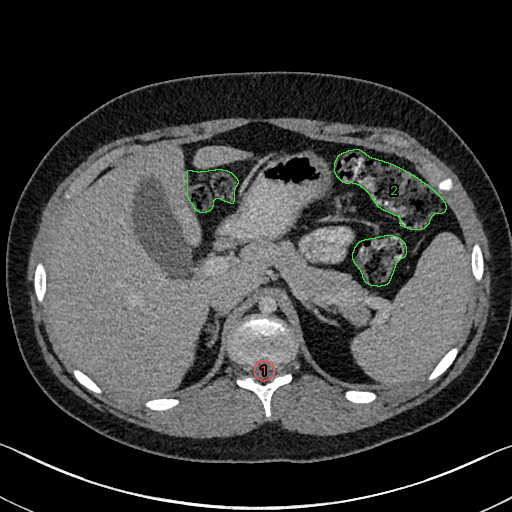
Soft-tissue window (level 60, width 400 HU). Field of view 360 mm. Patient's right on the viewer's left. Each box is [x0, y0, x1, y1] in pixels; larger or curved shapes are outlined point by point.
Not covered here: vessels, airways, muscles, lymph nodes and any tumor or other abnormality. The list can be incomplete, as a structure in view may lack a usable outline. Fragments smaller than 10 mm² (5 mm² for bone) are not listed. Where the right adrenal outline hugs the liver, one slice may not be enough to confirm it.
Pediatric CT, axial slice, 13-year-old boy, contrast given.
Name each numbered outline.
1: spinal canal
2: large intestine
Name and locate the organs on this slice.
[{"structure": "spinal canal", "location": ["outline 261,360 269,361 274,368 273,376 264,381 258,379 254,374 255,366"]},
{"structure": "liver", "location": ["outline 161,145 174,145 182,150 185,197 201,223 199,244 188,244 160,178 150,171 137,178 131,206 133,229 144,252 167,279 184,280 199,275 213,277 227,272 233,267 238,252 257,241 274,244 279,249 280,261 264,269 256,288 229,313 209,306 191,364 174,389 153,396 126,396 104,388 87,373 74,367 59,350 45,315 48,266 58,225 75,200 125,159", "outline 208,145 230,146 233,148 251,152 256,155 252,159 242,159 208,169 198,169 194,166 194,155 199,148"]},
{"structure": "gallbladder", "location": ["outline 146,173 153,174 159,180 173,219 181,231 184,243 190,249 193,261 193,275 190,277 166,276 160,265 145,251 138,238 133,220 133,200 136,184"]},
{"structure": "spleen", "location": ["outline 445,232 459,238 471,269 471,295 461,335 425,377 399,384 376,381 355,361 350,342 387,319 396,296 414,275 422,254 437,235"]},
{"structure": "stomach", "location": ["outline 295,152 311,152 328,162 332,177 330,200 311,201 295,226 277,240 255,239 241,245 233,237 215,235 218,225 236,210 259,170 274,158"]},
{"structure": "pancreas", "location": ["outline 283,239 287,239 293,244 305,263 350,274 364,287 365,293 362,296 340,298 307,298 292,293 276,269 282,261 282,252 277,242", "outline 353,303 364,303 371,311 371,319 365,327 354,327 343,316 337,313 333,313 330,309 330,306 334,305 345,310"]},
{"structure": "duodenum", "location": ["outline 220,237 232,239 236,243 234,246 227,250 219,251 213,248 211,244"]},
{"structure": "small intestine", "location": ["outline 338,224 349,225 355,232 355,238 348,248 345,261 338,265 315,265 307,262 299,248 298,243 300,239 314,228"]},
{"structure": "large intestine", "location": ["outline 215,169 227,170 237,178 238,183 234,190 234,201 233,203 230,203 216,198 209,211 199,212 194,208 187,197 186,171 192,170 199,172", "outline 353,149 359,149 372,158 393,164 420,179 443,199 445,211 435,213 422,229 410,229 400,225 400,219 378,207 362,187 355,183 342,182 336,176 334,162 337,156", "outline 384,235 393,235 400,238 405,243 406,254 396,263 387,284 380,286 370,285 364,281 360,270 354,263 352,252 359,241"]},
{"structure": "right adrenal gland", "location": ["outline 215,314 224,315 219,319 218,337 215,343 209,348 205,344 205,341 208,337 205,332 205,327 207,323 214,323"]},
{"structure": "left adrenal gland", "location": ["outline 307,300 310,301 323,316 337,320 340,326 328,324 309,311 305,304"]},
{"structure": "skeleton", "location": ["outline 38,265 41,265 45,272 46,285 41,300 38,298 36,294 34,284 35,273", "outline 76,370 80,371 87,376 100,390 96,392 82,384 75,376 74,372", "outline 155,399 174,399 177,400 177,403 164,410 152,409 146,405 148,402", "outline 285,375 290,375 291,379 287,383 277,387 272,393 269,404 270,414 268,416 266,415 264,405 258,395 252,390 242,387 237,383 238,380 250,378 254,383 257,383 261,386 265,386 271,383 277,377", "outline 253,319 266,319 271,322 273,321 280,324 283,330 282,331 278,327 274,330 273,333 264,334 257,329 253,329 249,325 245,325", "outline 349,391 370,392 375,397 371,401 366,403 353,402 346,397 346,393", "outline 453,349 457,351 451,363 439,375 430,379 430,376 436,366 443,357", "[439, 179, 451, 189]", "outline 476,245 479,248 483,262 482,272 479,279 474,275 471,264 472,252"]},
{"structure": "outer skin contour", "location": ["outline 229,72 317,72 359,78 394,88 440,116 483,167 510,222 510,330 482,382 444,418 410,435 327,461 184,461 129,447 91,429 62,410 30,373 10,316 6,248 16,205 36,167 68,129 117,96 165,80"]}]